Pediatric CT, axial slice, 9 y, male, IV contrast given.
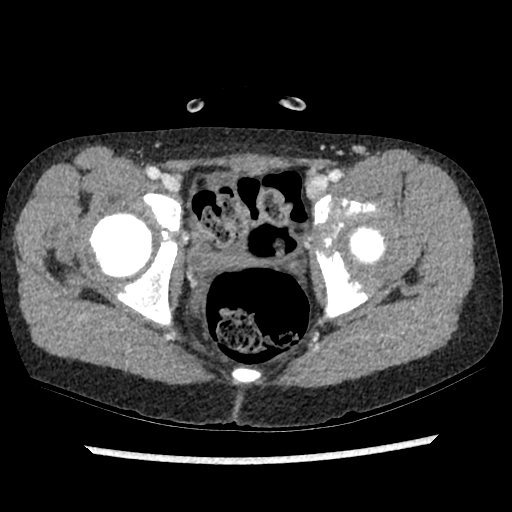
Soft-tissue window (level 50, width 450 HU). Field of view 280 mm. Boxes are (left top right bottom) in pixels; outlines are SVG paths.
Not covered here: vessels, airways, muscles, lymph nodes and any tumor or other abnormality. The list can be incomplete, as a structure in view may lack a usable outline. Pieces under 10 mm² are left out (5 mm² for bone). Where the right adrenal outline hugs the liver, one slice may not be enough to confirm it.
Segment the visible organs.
- Right femoral head: outline M118 213L135 216L147 226L151 235V247L148 258L139 269L126 275L113 277L99 268L90 236L101 219Z
- Urinary bladder: (187 245 247 274)
- Large intestine: outline M295 167L309 169L303 192L310 225L297 255L291 261L261 262L234 247L215 249L194 227L188 213V202L197 189L232 184L239 175L260 176L269 170Z
- Rectum: outline M247 265L269 266L294 275L305 286L312 307L309 330L299 347L278 361L260 367H246L224 356L209 340L203 325V297L210 279L224 270Z
- Small intestine: (206 171 234 186)
- Left femoral head: (348 225 385 263)
- Other bones: outline M162 230L166 231L169 238L177 245V253L168 281L167 301L170 320L167 324H161L147 318L118 299L117 296L125 290L124 287L126 285L140 278L151 266L164 240L161 234Z; (143 193 181 232); (233 368 259 381); (314 195 331 224); outline M316 251L322 252L326 257L338 252L344 267L349 274L347 281L349 283L357 282L361 286L358 290L363 292L367 296V299L346 312L333 317L328 316L326 314L327 290L317 260Z; (324 237 331 247); (334 223 343 236); (342 199 375 215)
- Skin surface: outline M191 126L382 136L425 146L454 161L471 179L483 200L501 273V320L485 355L459 375L385 407L315 425L279 428L191 425L153 419L70 393L33 376L18 349L1 298V213L15 178L40 152L64 140L113 132Z